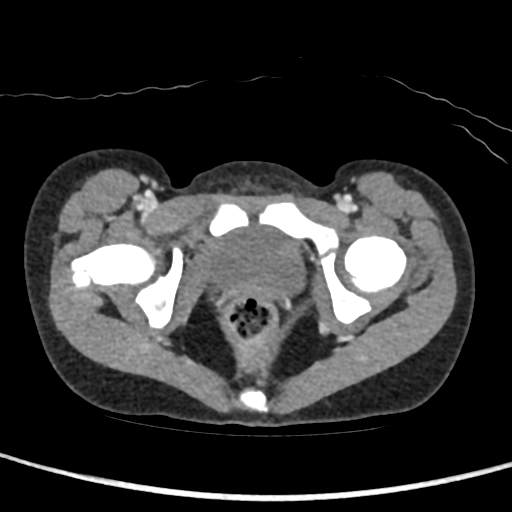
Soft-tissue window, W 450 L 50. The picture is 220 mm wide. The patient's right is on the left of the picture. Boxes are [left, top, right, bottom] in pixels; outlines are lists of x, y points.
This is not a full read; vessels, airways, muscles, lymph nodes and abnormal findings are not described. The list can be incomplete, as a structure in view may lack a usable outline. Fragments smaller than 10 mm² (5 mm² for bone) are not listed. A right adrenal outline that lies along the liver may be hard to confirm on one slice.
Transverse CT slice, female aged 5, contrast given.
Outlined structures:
[{"structure": "right proximal femur", "location": ["outline 113,244 136,245 147,251 156,264 152,276 140,283 97,284 91,280 87,287 76,285 72,280 71,261 100,247"]},
{"structure": "urinary bladder", "location": ["outline 251,225 276,228 294,243 305,265 305,286 298,294 274,297 249,291 221,290 210,285 212,256 219,241 230,232"]},
{"structure": "rectum", "location": ["outline 247,294 268,298 274,303 278,311 278,331 269,343 263,362 258,367 244,363 240,344 227,327 223,317 223,309 228,302"]},
{"structure": "left proximal femur", "location": ["outline 367,237 383,237 393,241 403,251 406,258 405,267 398,280 389,287 378,291 369,291 357,286 349,277 344,264 344,256 348,248 356,241"]},
{"structure": "other bones", "location": ["outline 176,247 182,254 182,270 175,291 172,312 169,320 162,327 152,327 149,323 148,317 135,300 141,290 153,284 161,276 163,277 169,272 172,266 173,250", "[210, 204, 248, 236]", "[241, 391, 266, 410]", "outline 282,202 292,203 309,220 333,229 338,239 337,246 330,248 321,254 311,238 296,238 274,225 260,222 260,214 268,205", "outline 332,252 335,254 333,264 334,272 340,283 348,291 367,300 370,306 369,311 358,316 349,323 340,321 334,313 330,291 321,263 322,258"]},
{"structure": "skin surface", "location": ["outline 104,148 131,149 147,154 177,180 187,180 213,167 235,161 270,162 312,180 326,179 344,165 361,159 400,162 428,175 443,188 458,209 469,236 474,262 471,320 458,357 444,382 426,401 407,411 343,423 286,428 215,426 126,415 102,409 80,397 58,375 38,335 25,282 24,235 32,203 48,175 73,156"]}]